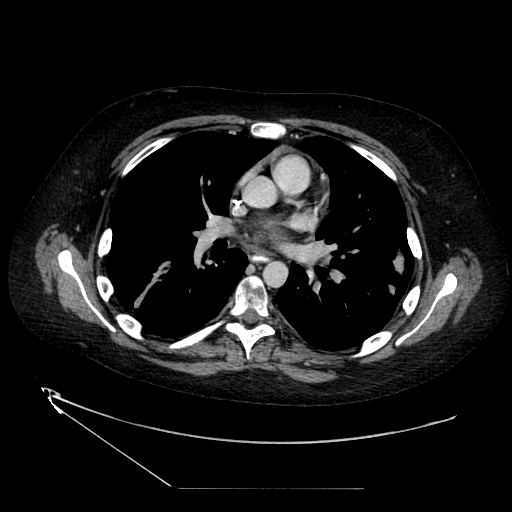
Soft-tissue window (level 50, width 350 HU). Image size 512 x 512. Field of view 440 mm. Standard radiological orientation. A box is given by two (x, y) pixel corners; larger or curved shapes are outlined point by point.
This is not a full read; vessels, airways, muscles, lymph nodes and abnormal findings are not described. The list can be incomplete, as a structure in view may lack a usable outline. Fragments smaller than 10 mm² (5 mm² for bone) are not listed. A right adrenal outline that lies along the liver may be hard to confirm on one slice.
Transverse CT slice, 16-year-old boy, with intravenous and oral contrast.
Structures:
[{"structure": "right lung", "location": ["outline (193, 132) (270, 140) (273, 148) (236, 177) (229, 203) (222, 213) (213, 213) (204, 196) (204, 185) (209, 186) (212, 182) (209, 178) (205, 180) (203, 173) (199, 177) (199, 195) (207, 218) (203, 227) (191, 232) (196, 239) (191, 255) (193, 265) (197, 270) (218, 266) (210, 254) (217, 240) (223, 240) (227, 250) (240, 250) (246, 256) (247, 264) (223, 306) (210, 319) (188, 333) (170, 337) (149, 329) (137, 318) (136, 311) (148, 291) (172, 268) (172, 261) (162, 261) (133, 304) (127, 306) (119, 297) (110, 274) (113, 235) (110, 213) (120, 184) (132, 170) (157, 150)"]},
{"structure": "spinal canal", "location": ["outline (247, 309) (252, 309) (258, 314) (259, 316) (254, 322) (250, 323) (242, 318) (242, 314)"]},
{"structure": "esophagus", "location": ["(250, 254)-(268, 261)"]},
{"structure": "left lung", "location": ["outline (316, 136) (340, 142) (370, 162) (393, 183) (405, 209) (405, 238) (413, 258) (405, 290) (397, 299) (391, 316) (374, 333) (343, 349) (322, 349) (309, 343) (286, 318) (276, 298) (294, 264) (303, 269) (307, 287) (321, 304) (320, 289) (325, 282) (330, 280) (340, 284) (348, 278) (330, 263) (340, 248) (338, 242) (328, 243) (324, 237) (316, 236) (332, 211) (330, 175) (303, 144) (305, 138) with a hole (360, 222) (362, 226) (354, 234) (351, 234) (352, 229) with a hole (354, 247) (360, 249) (356, 254) (347, 254) (343, 260) (339, 257) (340, 253) with a hole (399, 247) (404, 249) (406, 257) (403, 276) (395, 272) (391, 264) with a hole (388, 282) (396, 287) (394, 297) (387, 292) (385, 285)", "(316, 267)-(327, 280)"]},
{"structure": "bones", "location": ["outline (64, 250) (68, 250) (72, 255) (73, 268) (79, 276) (90, 303) (100, 313) (103, 318) (115, 329) (115, 331) (112, 331) (97, 316) (84, 299) (76, 280) (68, 273) (63, 271) (59, 266) (57, 257) (58, 254)", "outline (99, 276) (107, 278) (113, 288) (113, 291) (106, 301) (100, 295) (97, 287) (97, 278)", "outline (108, 229) (111, 231) (110, 248) (106, 253) (100, 256) (98, 254) (98, 246) (104, 232)", "outline (120, 314) (131, 316) (139, 323) (139, 335) (141, 337) (140, 338) (134, 337) (124, 331) (116, 318)", "outline (163, 138) (170, 139) (160, 147) (142, 158) (127, 172) (122, 173) (126, 165) (134, 156) (153, 142)", "outline (220, 314) (223, 318) (225, 316) (229, 316) (229, 320) (227, 322) (229, 324) (238, 323) (246, 330) (253, 329) (262, 324) (266, 324) (271, 327) (274, 332) (270, 335) (262, 336) (256, 340) (250, 348) (248, 358) (246, 356) (246, 350) (241, 340) (235, 333) (225, 328) (225, 323) (216, 327) (201, 339) (192, 344) (177, 348) (171, 347) (172, 344) (204, 328) (214, 325) (216, 323) (214, 320) (215, 318)", "outline (250, 276) (257, 277) (261, 281) (263, 286) (262, 287) (259, 285) (253, 288) (247, 280) (241, 285) (244, 288) (246, 294) (249, 292) (253, 292) (261, 300) (264, 299) (265, 291) (267, 300) (266, 316) (260, 315) (253, 307) (250, 306) (248, 306) (242, 313) (238, 315) (234, 315) (231, 312) (236, 304) (236, 290) (238, 286) (244, 279)", "outline (258, 123) (279, 124) (285, 130) (282, 134) (275, 138) (255, 135) (252, 132) (252, 125)", "outline (352, 146) (363, 148) (383, 161) (392, 170) (395, 175) (395, 179) (386, 174) (369, 159) (366, 159)", "outline (384, 331) (389, 332) (391, 335) (389, 339) (381, 347) (364, 355) (356, 355) (362, 350) (364, 342) (368, 338)", "outline (449, 273) (452, 273) (456, 277) (456, 288) (450, 294) (440, 298) (436, 302) (428, 318) (411, 335) (397, 345) (396, 341) (404, 334) (410, 332) (425, 317) (432, 306) (436, 295) (441, 289) (445, 277)", "outline (416, 286) (418, 286) (419, 288) (418, 300) (413, 311) (408, 314) (406, 313) (403, 307) (403, 302) (409, 292)", "outline (409, 228) (414, 232) (418, 239) (421, 249) (420, 258) (413, 254) (408, 243) (407, 230)"]},
{"structure": "skin surface", "location": ["outline (170, 86) (213, 86) (250, 92) (353, 94) (407, 108) (438, 124) (453, 138) (471, 165) (503, 235) (510, 267) (510, 290) (503, 314) (495, 327) (461, 360) (424, 383) (376, 399) (319, 407) (262, 405) (181, 393) (126, 377) (37, 337) (17, 315) (8, 289) (10, 250) (26, 206) (65, 147) (95, 114) (128, 96)"]}]